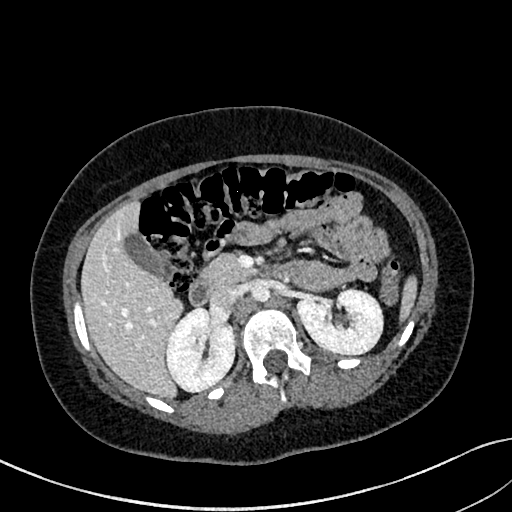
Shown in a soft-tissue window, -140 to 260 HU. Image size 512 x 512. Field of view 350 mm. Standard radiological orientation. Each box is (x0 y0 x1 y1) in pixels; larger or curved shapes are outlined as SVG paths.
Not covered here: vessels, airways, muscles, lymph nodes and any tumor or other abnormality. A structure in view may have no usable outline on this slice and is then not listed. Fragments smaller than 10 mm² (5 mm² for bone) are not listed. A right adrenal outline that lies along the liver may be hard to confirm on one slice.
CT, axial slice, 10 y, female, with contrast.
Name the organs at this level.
Liver, gallbladder, large bowel, right kidney, duodenum, pancreas, small bowel, vertebral canal, left kidney and spleen.
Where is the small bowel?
Outline M353 192L360 193L364 199L361 213L369 215L387 235L390 254L377 266V276L373 281L351 280L325 292H314L302 289L286 276L267 273V264L305 259L339 268L347 265L315 241L303 237L277 236L252 246L229 244L206 262L202 261L204 243L227 218L260 223L295 210L314 209L332 197Z.
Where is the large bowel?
Outline M228 165H279L293 171H342L354 176L356 186L351 191L330 195L313 207H298L258 218L229 216L203 230L194 229L189 235L187 249L193 266V279L187 289L175 291L167 283L163 260L138 226L142 201L169 184L195 182Z; (377 258 403 306).
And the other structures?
Liver: outline M135 200L138 202L136 224L121 236L120 251L134 266L164 284L183 305L182 312L168 330L163 349V364L177 389L174 397L144 391L120 377L94 345L87 326L81 291L86 253L100 226L117 210Z
Gallbladder: outline M129 232H136L140 234L158 256L163 265V279L157 278L137 265L123 251L122 238Z
Right kidney: outline M197 308L206 309L209 315V323L201 336L197 353L205 357L217 329L228 324L233 330L234 357L230 368L220 380L201 391L189 392L181 388L173 379L167 366L166 352L170 334L175 325L187 313Z
Duodenum: (189 277 221 305)
Pancreas: (201 253 250 283)
Vertebral canal: (263 350 287 374)
Left kidney: outline M348 289L367 292L375 298L383 312V327L378 340L367 352L355 355L331 352L320 347L303 326L297 311V303L300 300L304 298L317 300L325 306L328 322L336 329L343 330L348 325V313L339 305L337 296Z
Spleen: (399 273 417 322)
Bone: outline M77 304L81 310L84 320L89 345L88 349L82 344L75 326L74 310Z; outline M148 397L162 401L172 408L173 411L168 412L154 407L148 402Z; (208 387 223 399); outline M267 310L279 311L286 316L296 332L295 341L300 351L310 359L309 372L306 374L300 369L288 365V355L284 350L275 346L269 349L262 360L266 371L264 378L268 382L274 378L276 386L254 381L252 363L243 343V333L247 323L258 312Z; (338 359 359 368); (399 322 413 345)
Body surface (skin): outline M232 106H283L329 116L371 136L423 174L454 210L469 244L473 263V300L467 334L455 369L439 394L416 414L371 437L257 465L175 461L137 455L112 447L89 434L54 395L40 364L32 326L30 278L34 256L44 228L64 191L84 165L101 150L146 124L180 114Z